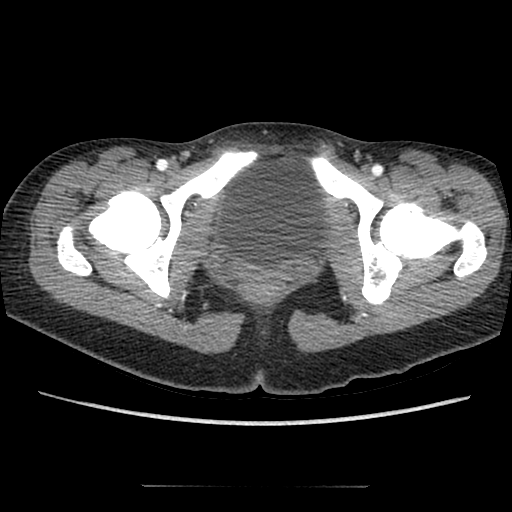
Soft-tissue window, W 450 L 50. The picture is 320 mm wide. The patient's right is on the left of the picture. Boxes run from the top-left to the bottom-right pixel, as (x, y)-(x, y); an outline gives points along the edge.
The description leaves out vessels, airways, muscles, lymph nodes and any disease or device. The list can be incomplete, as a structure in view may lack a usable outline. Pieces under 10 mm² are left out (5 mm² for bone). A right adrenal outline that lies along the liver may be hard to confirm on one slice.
Axial CT, 15 y, girl, IV and oral contrast given.
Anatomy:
Upper right femur: outline (64, 226) (71, 227) (73, 247) (91, 266) (91, 272) (88, 275) (80, 275) (67, 270) (59, 260) (58, 237); outline (129, 191) (137, 192) (147, 198) (154, 205) (159, 216) (159, 230) (155, 239) (148, 247) (135, 253) (110, 249) (89, 230) (90, 222) (108, 207) (109, 200)
Bladder: outline (270, 150) (305, 156) (316, 174) (328, 218) (326, 256) (321, 265) (293, 259) (272, 271) (262, 271) (230, 259) (214, 248) (214, 225) (223, 186) (238, 171)
Rectum: (239, 281)-(285, 303)
Upper left femur: outline (405, 204) (415, 204) (428, 217) (449, 224) (458, 232) (468, 221) (478, 227) (486, 245) (486, 255) (482, 264) (476, 270) (462, 276) (454, 273) (454, 268) (464, 250) (464, 243) (460, 239) (454, 239) (435, 253) (422, 257) (406, 258) (387, 249) (379, 235) (382, 218) (392, 208)
Remaining bones: outline (226, 152) (253, 152) (256, 155) (234, 173) (212, 197) (203, 197) (194, 193) (184, 202) (180, 214) (180, 232) (167, 267) (169, 293) (166, 297) (162, 297) (152, 291) (127, 266) (124, 259) (128, 254) (135, 254) (148, 248) (159, 234) (163, 238) (167, 235) (170, 219) (161, 198) (211, 167); outline (315, 158) (326, 159) (382, 202) (371, 221) (370, 237) (373, 242) (379, 241) (387, 250) (399, 256) (401, 268) (389, 295) (380, 303) (371, 303) (362, 294) (364, 266) (358, 240) (360, 221) (358, 207) (353, 200) (347, 197) (336, 198) (324, 189) (312, 164)
Body surface (skin): outline (246, 122) (308, 124) (370, 142) (426, 142) (467, 150) (486, 159) (497, 174) (510, 213) (510, 297) (497, 334) (482, 345) (435, 359) (403, 373) (358, 380) (322, 393) (211, 393) (177, 389) (136, 377) (72, 349) (18, 322) (9, 314) (1, 297) (1, 214) (19, 184) (41, 161) (66, 146) (87, 140) (139, 138) (182, 142)